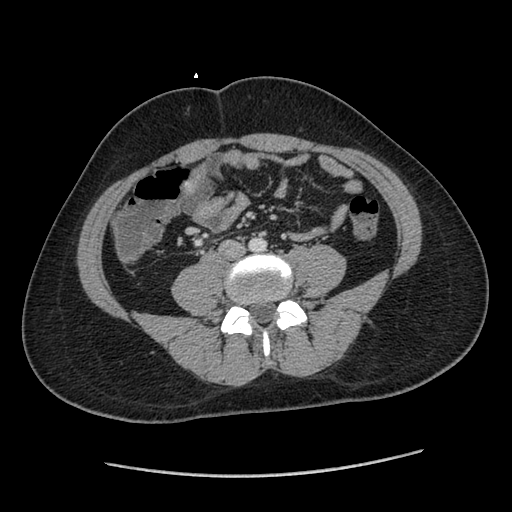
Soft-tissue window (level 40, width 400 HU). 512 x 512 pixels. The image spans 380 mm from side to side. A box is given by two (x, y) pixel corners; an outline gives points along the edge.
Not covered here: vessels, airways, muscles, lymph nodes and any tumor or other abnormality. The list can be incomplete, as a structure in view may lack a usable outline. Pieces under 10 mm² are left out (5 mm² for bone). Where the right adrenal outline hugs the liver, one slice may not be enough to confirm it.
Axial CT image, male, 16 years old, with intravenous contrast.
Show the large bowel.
Outline (178, 164) (183, 164) (190, 172) (190, 177) (180, 193) (179, 212) (165, 224) (161, 237) (137, 262) (132, 265) (123, 264) (111, 228) (114, 212) (138, 179) (157, 168); outline (359, 193) (371, 194) (376, 197) (378, 202) (378, 220) (376, 233) (371, 239) (363, 241) (358, 239) (354, 234) (352, 220) (348, 207) (350, 199) (354, 195).
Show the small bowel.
Outline (231, 149) (243, 153) (259, 152) (280, 159) (302, 153) (308, 156) (303, 163) (286, 168) (287, 182) (283, 189) (278, 188) (283, 169) (278, 162) (262, 160) (258, 167) (225, 164) (222, 170) (223, 177) (215, 179) (215, 192) (231, 194) (241, 190) (249, 201) (225, 230) (217, 232) (200, 225) (184, 213) (182, 197) (195, 169) (208, 156); outline (341, 203) (345, 204) (346, 206) (346, 214) (343, 221) (335, 231) (325, 233) (319, 237) (304, 242) (296, 242) (286, 239) (284, 237) (284, 235) (288, 232) (307, 233) (315, 227) (325, 227) (331, 221) (337, 206); outline (322, 153) (331, 156) (349, 167) (354, 178) (362, 185) (361, 190) (355, 193) (347, 191) (345, 189) (347, 180) (344, 177) (332, 175) (325, 170) (320, 164) (318, 157).
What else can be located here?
- Bone: outline (233, 307) (243, 308) (247, 311) (247, 319) (251, 329) (250, 333) (228, 333) (222, 330) (222, 323) (224, 318) (230, 309); outline (256, 255) (269, 255) (279, 258) (287, 264) (289, 267) (289, 273) (283, 275) (276, 268) (260, 268) (253, 269) (250, 271) (245, 270) (234, 272) (235, 266) (240, 261); (264, 335)-(269, 354); outline (289, 300) (296, 303) (301, 308) (305, 315) (305, 319) (301, 323) (290, 325) (283, 329) (278, 325) (278, 319) (280, 315) (278, 307) (281, 303)
- Body surface (skin): outline (256, 76) (298, 80) (336, 96) (419, 161) (446, 190) (471, 228) (487, 271) (487, 310) (477, 338) (459, 361) (437, 377) (414, 389) (382, 399) (200, 417) (172, 423) (117, 421) (64, 402) (43, 385) (30, 366) (22, 340) (22, 313) (30, 278) (46, 237) (92, 154) (121, 118) (157, 95) (181, 88) (221, 88)